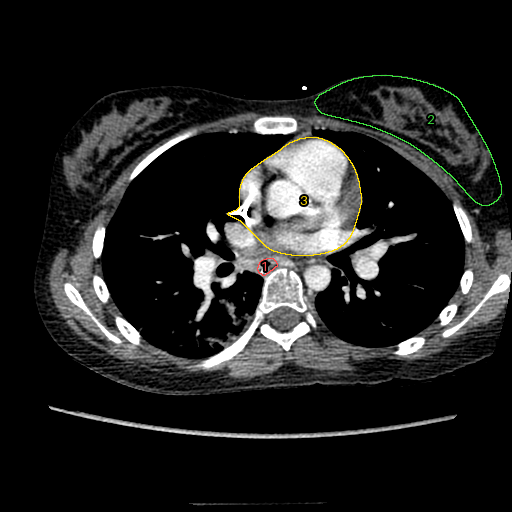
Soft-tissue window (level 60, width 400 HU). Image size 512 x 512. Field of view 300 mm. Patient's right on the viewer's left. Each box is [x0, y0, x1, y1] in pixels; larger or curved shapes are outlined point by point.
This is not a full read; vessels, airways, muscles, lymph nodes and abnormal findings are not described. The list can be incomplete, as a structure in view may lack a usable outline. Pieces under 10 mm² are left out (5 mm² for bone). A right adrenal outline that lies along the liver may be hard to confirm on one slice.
Axial CT image, 12-year-old girl, IV and oral contrast given.
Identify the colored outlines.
1: esophagus
2: left breast
3: heart
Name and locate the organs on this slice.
[{"structure": "vertebral canal", "location": ["[271, 307, 296, 328]"]},
{"structure": "right lung", "location": ["outline 219,133 258,134 280,139 239,178 233,202 235,207 224,213 228,218 221,228 216,226 212,217 206,221 208,241 201,253 195,255 186,243 179,242 179,250 191,263 191,284 200,292 189,299 195,307 187,323 194,325 195,329 189,338 155,345 142,334 147,323 135,326 112,296 102,264 106,231 131,183 159,156 185,140 with a hole 174,230 180,234 161,242 138,235", "outline 214,303 216,303 219,307 219,312 228,317 229,324 226,324 224,326 223,331 214,335 208,335 204,331 204,327 201,323 207,317 206,315", "[211, 244, 232, 259]", "[218, 264, 232, 275]", "outline 245,272 257,275 261,279 261,287 259,290 257,302 253,310 251,312 245,310 239,313 237,311 238,306 232,298 225,295 223,292 234,285 238,280 238,277"]},
{"structure": "left lung", "location": ["outline 321,130 361,134 392,150 439,189 459,226 463,238 463,264 457,286 430,322 396,343 360,345 343,339 326,324 316,307 316,298 331,284 335,270 338,277 346,281 340,289 347,306 351,294 366,300 367,288 379,298 382,293 377,289 378,285 367,284 378,280 380,261 391,247 418,237 416,231 408,231 380,237 364,247 351,250 347,257 359,281 354,286 350,284 343,269 329,258 353,247 374,232 377,225 359,226 364,196 358,170 337,143 318,134 with a hole 390,199 396,204 387,210 385,206 with a hole 402,281 417,283 426,290 406,286"]},
{"structure": "heart", "location": ["outline 305,137 322,138 344,152 357,174 361,204 353,231 343,245 320,254 291,255 269,249 227,213 239,206 240,184 251,168 289,142"]},
{"structure": "esophagus", "location": ["[257, 258, 277, 275]"]},
{"structure": "right breast", "location": ["outline 155,87 188,87 221,94 231,100 231,108 222,115 172,131 149,145 117,173 90,210 72,211 55,202 50,194 52,171 59,149 72,128 96,102 109,94"]},
{"structure": "left breast", "location": ["outline 372,75 412,78 456,96 491,154 501,184 498,199 489,205 481,205 440,166 409,143 369,125 327,115 317,109 314,101 319,94 347,80"]},
{"structure": "bone", "location": ["outline 67,283 72,285 77,290 85,306 92,316 107,331 120,340 118,343 111,340 101,330 92,317 79,306 76,305 68,297 64,289 65,284", "[92, 228, 104, 256]", "[93, 276, 108, 302]", "outline 117,318 123,319 136,330 138,333 138,342 136,344 133,344 121,333 116,323", "outline 188,133 190,133 188,136 174,143 161,152 135,176 131,177 135,168 148,155 170,140", "outline 283,268 292,271 299,278 302,291 301,296 304,299 303,302 306,308 300,312 288,305 280,305 266,313 263,312 261,317 256,320 258,323 253,333 240,351 216,365 210,367 205,365 208,360 236,342 249,329 256,317 256,312 260,308 259,305 264,296 263,290 266,278 276,270", "[254, 117, 296, 133]", "outline 302,322 304,322 308,326 308,331 296,338 291,343 289,349 287,350 284,349 276,341 266,337 260,330 261,326 267,324 277,333 290,333 298,324", "[307, 314, 315, 326]", "[396, 337, 423, 355]", "[440, 305, 456, 325]", "outline 502,274 506,274 508,277 508,287 505,290 495,293 487,298 473,315 458,329 452,334 444,336 443,333 447,329 452,328 462,322 484,299 484,297 494,282", "outline 454,207 460,208 468,219 471,228 470,240 466,239 462,231", "[461, 271, 472, 293]"]},
{"structure": "body surface (skin)", "location": ["outline 368,74 420,78 456,95 496,164 501,191 510,211 510,302 505,308 493,348 481,360 430,381 394,380 379,385 349,387 318,384 295,389 262,388 209,395 167,395 113,381 75,361 62,350 50,336 38,312 34,272 56,153 68,131 95,102 114,92 148,86 191,86 239,98 285,100"]}]